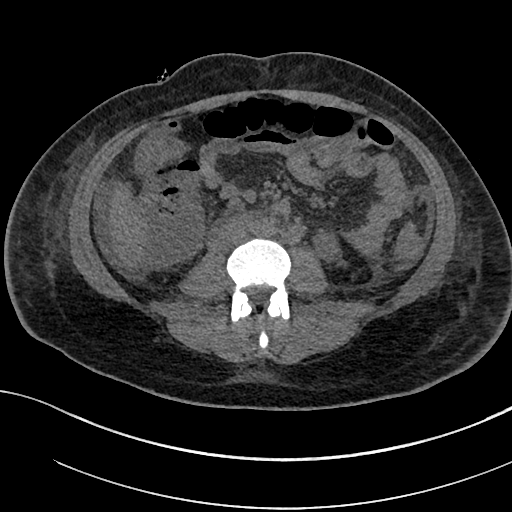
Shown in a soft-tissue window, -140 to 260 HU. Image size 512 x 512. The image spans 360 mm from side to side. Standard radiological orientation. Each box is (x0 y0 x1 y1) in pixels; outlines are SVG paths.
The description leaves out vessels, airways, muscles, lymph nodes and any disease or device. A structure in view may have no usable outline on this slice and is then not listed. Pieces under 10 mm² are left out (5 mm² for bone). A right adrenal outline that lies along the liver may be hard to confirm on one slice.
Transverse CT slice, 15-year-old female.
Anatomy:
| Structure | Location |
|---|---|
| Liver | (111 181 144 267) |
| Small intestine | outline M251 95L327 104L354 113L355 121L345 133L332 137L314 133L306 139L305 147L313 155L340 157L374 146L398 156L404 180L411 186L410 196L405 213L390 222L379 257H362L341 236L344 232L361 228L366 223L368 209L379 198L373 168L362 177H354L344 171L334 173L325 180V189L320 190L294 178L280 154L243 149L238 153H220L215 159V168L222 178L237 188L253 189L257 201L250 204L239 195L223 200L218 191L207 189L199 148L210 138L201 127L198 115Z; (269 197 290 222) |
| Large intestine | outline M173 117L180 118V134L188 141L187 155L194 158L201 168L199 191L206 218L205 243L199 254L182 267L172 271H145L142 266L146 252V223L144 210L133 187L134 152L148 130Z; outline M363 118L379 120L395 133L397 139L391 149H385L377 144H372L341 155H320L312 152L308 148L307 143L311 137L337 138L349 132L355 124Z; (392 220 422 273) |
| Left kidney | (310 228 342 265) |
| Skeleton | outline M255 239L276 243L289 258V272L283 280L289 310L286 319L281 314L272 316L268 312L270 297L277 288L266 282L251 283L239 289L246 295L251 310L236 321L232 319V297L236 290V283L228 273V259L238 247Z; (260 333 267 347) |
| Outer skin contour | outline M226 52L246 56L315 52L352 62L406 92L447 131L477 171L510 233V321L480 359L424 391L401 397L307 411L221 409L163 399L95 373L39 341L24 328L1 270V241L14 201L34 165L75 122L109 98L143 84L158 86L181 66L203 56Z |